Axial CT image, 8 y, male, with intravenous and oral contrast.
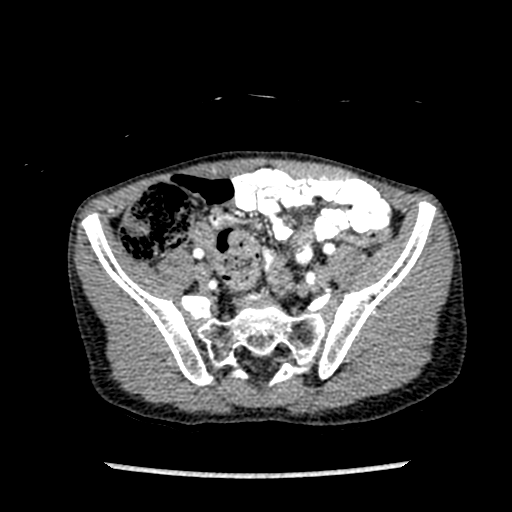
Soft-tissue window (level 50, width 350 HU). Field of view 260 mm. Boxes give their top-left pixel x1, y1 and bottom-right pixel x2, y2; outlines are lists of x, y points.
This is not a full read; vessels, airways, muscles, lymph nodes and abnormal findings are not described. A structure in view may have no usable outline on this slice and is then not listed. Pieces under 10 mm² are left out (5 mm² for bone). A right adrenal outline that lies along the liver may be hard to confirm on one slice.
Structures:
[{"structure": "large intestine", "location": ["outline [176, 173, 224, 177, 233, 181, 233, 197, 211, 206, 204, 213, 204, 220, 210, 225, 239, 226, 250, 234, 260, 258, 260, 276, 251, 287, 233, 290, 222, 284, 211, 268, 207, 250, 201, 245, 177, 250, 153, 263, 135, 261, 121, 249, 116, 237, 121, 215, 145, 188]", "outline [276, 271, 285, 271, 293, 278, 294, 285, 290, 293, 282, 294, 274, 289, 270, 280, 270, 276, 273, 272]", "outline [384, 229, 388, 230, 389, 234, 382, 242, 376, 245, 366, 247, 361, 246, 358, 242, 361, 235, 368, 232]"], "area": "about 27.7 cm² on this slice"},
{"structure": "small intestine", "location": ["outline [270, 167, 311, 179, 359, 178, 388, 201, 392, 220, 386, 227, 374, 231, 346, 232, 322, 239, 317, 232, 320, 206, 314, 202, 291, 208, 286, 213, 291, 234, 285, 240, 277, 239, 271, 221, 260, 213, 253, 213, 247, 221, 209, 221, 213, 208, 237, 198, 236, 176]", "x1=262 y1=244 x2=276 y2=270", "outline [303, 227, 308, 227, 311, 231, 313, 237, 313, 249, 311, 257, 307, 261, 300, 263, 296, 261, 294, 254, 298, 234, 300, 229]"], "area": "about 22.6 cm² on this slice"},
{"structure": "skeleton", "location": ["outline [94, 213, 97, 214, 107, 244, 122, 271, 145, 292, 157, 298, 170, 300, 181, 314, 205, 371, 212, 378, 209, 383, 198, 385, 183, 373, 153, 319, 106, 271, 82, 225, 82, 221]", "outline [184, 296, 203, 296, 206, 298, 210, 303, 208, 311, 210, 314, 209, 317, 195, 318, 191, 312, 182, 305, 182, 298]", "outline [261, 303, 272, 306, 292, 318, 298, 315, 303, 317, 305, 314, 318, 314, 321, 317, 324, 333, 311, 359, 298, 363, 292, 349, 280, 340, 268, 353, 263, 354, 252, 352, 240, 343, 230, 349, 234, 363, 213, 363, 208, 344, 197, 334, 197, 327, 211, 319, 221, 323, 233, 320, 246, 308, 260, 309]", "x1=271 y1=363 x2=306 y2=383", "x1=308 y1=293 x2=330 y2=311", "outline [422, 201, 435, 208, 422, 250, 401, 281, 378, 302, 373, 309, 374, 313, 370, 313, 366, 318, 337, 367, 330, 375, 322, 378, 319, 372, 320, 360, 337, 308, 346, 294, 357, 292, 378, 282, 393, 267, 412, 234, 419, 203]"]},
{"structure": "outer skin contour", "location": ["outline [239, 150, 292, 151, 329, 158, 418, 186, 440, 201, 459, 243, 467, 321, 463, 363, 448, 385, 423, 401, 386, 417, 342, 426, 273, 422, 178, 424, 137, 415, 113, 405, 97, 392, 88, 372, 68, 285, 67, 241, 74, 214, 88, 197, 124, 180, 173, 168, 202, 156]"]}]